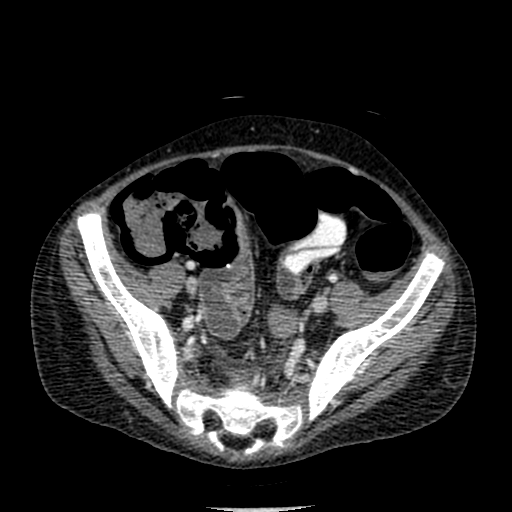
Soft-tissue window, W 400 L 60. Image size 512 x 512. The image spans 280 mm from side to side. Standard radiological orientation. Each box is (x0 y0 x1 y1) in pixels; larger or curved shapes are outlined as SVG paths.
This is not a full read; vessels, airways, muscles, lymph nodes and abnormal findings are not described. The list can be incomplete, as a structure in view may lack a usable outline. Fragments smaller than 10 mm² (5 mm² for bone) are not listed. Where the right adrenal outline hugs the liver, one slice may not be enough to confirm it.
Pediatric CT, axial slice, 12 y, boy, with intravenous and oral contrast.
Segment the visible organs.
[{"structure": "large intestine", "location": ["outline M244 151L287 154L305 168L322 163L339 165L382 187L399 206L413 235L399 271L383 283L373 282L364 276L351 257L352 236L361 224L352 212L346 215L319 207L315 226L310 232L279 244L261 240L257 231L244 221L242 226L253 249V308L233 338L223 340L210 334L201 316L202 266L181 253L152 266L133 261L121 247L118 225L110 215L109 202L116 192L141 174L189 158L200 157L213 162L225 154Z"], "area": "85.8 cm²"},
{"structure": "small intestine", "location": ["outline M321 211L334 214L343 223L345 230L343 241L337 251L318 264L306 284L293 298L283 297L278 291L280 258L287 248L308 236L316 228Z"], "area": "8.8 cm²"},
{"structure": "bones", "location": ["outline M87 214H97L100 217L107 253L123 286L136 300L163 320L173 340L177 376L168 404L146 372L142 358L128 333L126 322L100 288L92 271L78 227V219Z", "outline M184 390L214 399L223 398L234 390L246 392L264 406L289 410L298 408L301 412V423L280 445H277L274 437L278 425L273 417L260 419L246 433H235L226 428L214 409L207 407L201 414L203 429L201 432L195 433L181 419L176 410V401Z", "(209 433 221 447)", "(247 441 261 451)", "outline M428 254L436 256L443 265L416 313L404 327L377 346L366 357L367 362L359 365L352 378L311 418L309 391L324 355L340 336L367 326L383 315L407 289Z"]},
{"structure": "skin surface", "location": ["outline M247 114L315 120L358 134L398 169L442 223L471 277L476 335L467 384L451 409L433 423L399 437L341 447L284 465L230 469L163 451L83 419L58 405L44 389L32 343L30 294L38 254L57 219L85 192L152 150L212 122Z"]}]